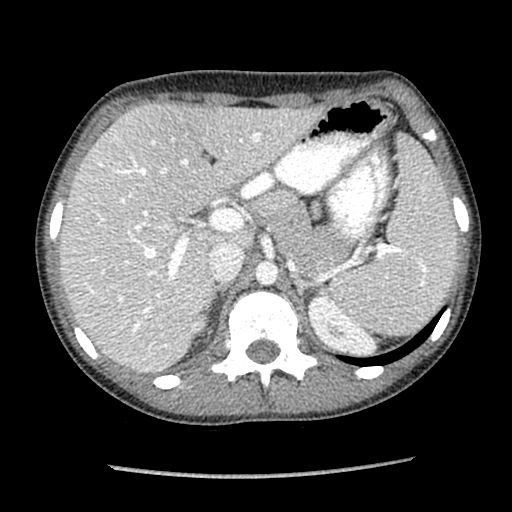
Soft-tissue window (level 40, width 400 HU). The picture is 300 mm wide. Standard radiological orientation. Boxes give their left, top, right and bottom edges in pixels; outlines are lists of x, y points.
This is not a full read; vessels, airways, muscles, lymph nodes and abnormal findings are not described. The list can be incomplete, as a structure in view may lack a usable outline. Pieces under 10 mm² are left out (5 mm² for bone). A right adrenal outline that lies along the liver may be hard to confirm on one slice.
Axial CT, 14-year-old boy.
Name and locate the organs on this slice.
The liver is at outline (141, 104) (199, 104) (233, 108) (323, 105) (313, 120) (261, 169) (187, 215) (187, 221) (197, 228) (234, 232) (248, 227) (254, 232) (254, 237) (245, 251) (236, 278) (230, 282) (217, 280) (214, 283) (210, 301) (191, 327) (185, 354) (156, 372) (124, 367) (96, 345) (72, 314) (60, 272) (62, 223) (78, 169) (102, 134) (126, 112); left=246, top=190, right=296, bottom=220. Gallbladder: left=189, top=203, right=213, bottom=223. The right kidney is at left=193, top=312, right=207, bottom=333. Duodenum: outline (230, 190) (238, 199) (244, 201) (245, 203) (235, 202) (216, 207) (211, 202) (215, 198). Stomach at outline (364, 96) (384, 100) (391, 107) (393, 117) (387, 134) (390, 170) (387, 199) (379, 219) (363, 237) (353, 243) (344, 241) (332, 225) (326, 198) (320, 194) (307, 195) (287, 186) (274, 187) (250, 199) (242, 199) (236, 194) (234, 190) (238, 186) (274, 163) (327, 107). Spinal canal at left=246, top=340, right=281, bottom=364. The pancreas is at outline (300, 199) (305, 203) (311, 226) (322, 224) (329, 226) (337, 238) (347, 244) (351, 250) (351, 254) (345, 261) (315, 276) (303, 274) (296, 264) (281, 252) (273, 235) (260, 224) (289, 211). Left adrenal gland at outline (290, 271) (305, 279) (318, 283) (321, 287) (307, 287) (303, 291) (303, 299) (301, 299) (296, 284) (289, 274). Small intestine at left=310, top=199, right=324, bottom=221. The left kidney is at outline (318, 296) (324, 297) (330, 301) (341, 315) (366, 333) (375, 342) (375, 349) (368, 354) (354, 354) (332, 347) (321, 339) (313, 329) (310, 318) (310, 305). Spleen: outline (398, 131) (415, 138) (434, 163) (447, 195) (455, 231) (455, 257) (447, 297) (425, 324) (405, 335) (377, 333) (358, 325) (336, 304) (331, 291) (331, 283) (339, 272) (352, 272) (368, 266) (388, 250) (388, 224) (400, 193). The left lung is at outline (432, 322) (434, 324) (433, 328) (417, 346) (404, 355) (392, 361) (382, 363) (379, 365) (359, 365) (351, 361) (352, 359) (374, 358) (377, 356) (382, 356) (390, 352) (393, 352) (412, 340). Skeleton: left=49, top=203, right=62, bottom=238; outline (76, 328) (79, 328) (91, 342) (97, 354) (94, 358) (89, 355) (80, 345) (75, 333); left=154, top=375, right=180, bottom=389; outline (259, 291) (285, 297) (298, 319) (295, 331) (299, 340) (297, 348) (316, 361) (304, 370) (301, 379) (292, 373) (274, 368) (270, 371) (267, 384) (257, 370) (237, 374) (229, 380) (224, 372) (215, 372) (211, 368) (222, 363) (230, 353) (231, 348) (227, 344) (231, 338) (229, 315) (234, 305) (243, 296) with a hole (265, 336) (275, 341) (281, 351) (272, 362) (259, 364) (252, 361) (245, 354) (245, 350) (252, 341); left=356, top=366, right=383, bottom=379; left=423, top=130, right=435, bottom=140; left=431, top=310, right=449, bottom=340; left=453, top=198, right=468, bottom=231. The outer skin contour is at outline (202, 69) (395, 72) (420, 91) (446, 126) (465, 165) (479, 213) (481, 250) (477, 280) (465, 319) (450, 346) (430, 369) (401, 392) (362, 411) (319, 421) (185, 425) (151, 417) (119, 401) (91, 380) (61, 343) (40, 290) (35, 233) (42, 196) (63, 147) (89, 109) (120, 84).